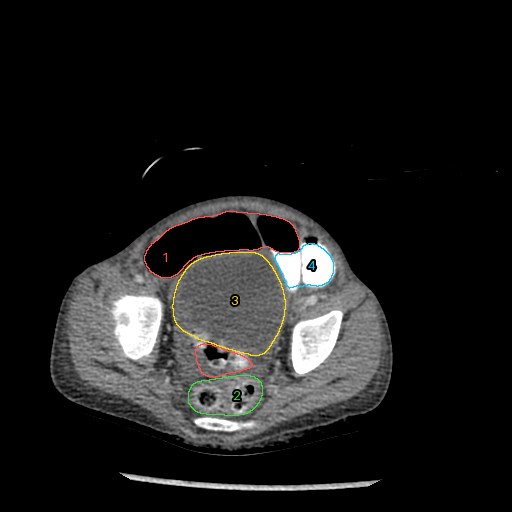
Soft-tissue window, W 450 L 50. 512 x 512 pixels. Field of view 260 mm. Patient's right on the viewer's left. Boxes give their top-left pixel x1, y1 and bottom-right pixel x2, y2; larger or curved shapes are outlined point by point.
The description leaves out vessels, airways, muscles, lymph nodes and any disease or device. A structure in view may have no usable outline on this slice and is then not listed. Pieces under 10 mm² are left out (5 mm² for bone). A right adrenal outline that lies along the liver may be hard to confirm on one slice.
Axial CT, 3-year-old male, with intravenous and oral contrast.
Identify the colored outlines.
1: large intestine
2: rectum
3: urinary bladder
4: small intestine
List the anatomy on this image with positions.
- Large intestine: outline [225, 211, 266, 214, 289, 221, 299, 239, 298, 250, 278, 252, 265, 246, 253, 250, 205, 253, 194, 257, 171, 277, 160, 277, 146, 266, 146, 250, 166, 230, 197, 217]; outline [203, 343, 212, 344, 228, 351, 240, 354, 246, 357, 250, 361, 252, 366, 240, 371, 230, 372, 215, 377, 207, 376, 200, 371, 195, 354, 196, 347]; 18.4 cm²
- Urinary bladder: outline [229, 252, 262, 255, 272, 266, 283, 289, 285, 309, 281, 326, 269, 348, 259, 355, 198, 339, 183, 331, 174, 320, 174, 292, 185, 269, 200, 258]; 23.8 cm²
- Rectum: outline [236, 375, 254, 376, 261, 382, 261, 398, 257, 405, 249, 412, 238, 415, 206, 414, 195, 411, 188, 403, 188, 391, 193, 383]; 6.6 cm²
- Small intestine: outline [308, 243, 317, 244, 330, 255, 333, 261, 333, 273, 331, 278, 328, 282, 318, 286, 308, 284, 289, 288, 274, 259, 275, 255, 277, 253, 294, 253]; 5.0 cm²
- Bones: outline [127, 295, 154, 298, 158, 300, 161, 308, 160, 323, 151, 351, 136, 359, 124, 353, 118, 339, 119, 335, 115, 333, 118, 324, 127, 326, 130, 322, 129, 316, 124, 311, 118, 315, 114, 313, 117, 308, 116, 303]; outline [207, 417, 216, 418, 219, 420, 227, 420, 238, 424, 250, 422, 252, 425, 250, 427, 241, 426, 238, 429, 227, 430, 207, 428, 203, 425, 197, 424, 195, 421, 197, 419]; outline [333, 310, 340, 311, 342, 315, 332, 350, 317, 366, 303, 374, 299, 374, 294, 369, 291, 358, 294, 328, 302, 321, 312, 320, 328, 314]
- Skin surface: outline [238, 196, 271, 200, 311, 219, 336, 242, 354, 272, 373, 293, 385, 316, 392, 349, 391, 374, 381, 400, 355, 419, 307, 437, 261, 448, 220, 450, 189, 445, 136, 423, 83, 407, 65, 397, 53, 381, 50, 355, 60, 306, 73, 280, 88, 267, 121, 250, 172, 215, 201, 202]